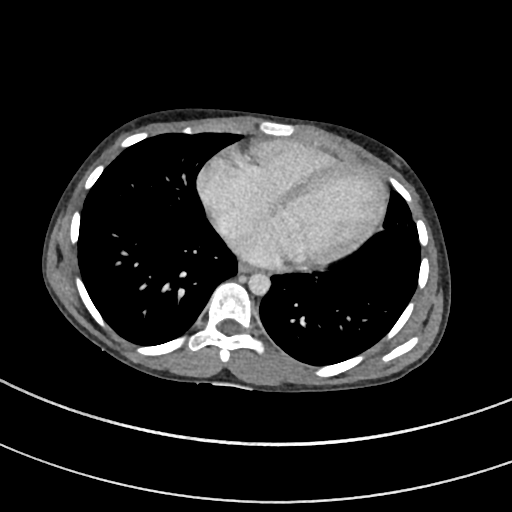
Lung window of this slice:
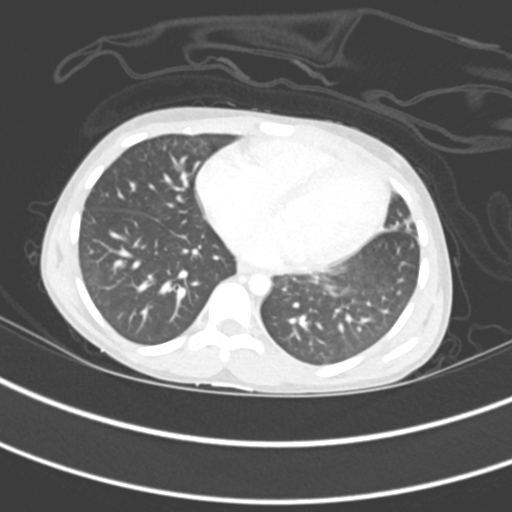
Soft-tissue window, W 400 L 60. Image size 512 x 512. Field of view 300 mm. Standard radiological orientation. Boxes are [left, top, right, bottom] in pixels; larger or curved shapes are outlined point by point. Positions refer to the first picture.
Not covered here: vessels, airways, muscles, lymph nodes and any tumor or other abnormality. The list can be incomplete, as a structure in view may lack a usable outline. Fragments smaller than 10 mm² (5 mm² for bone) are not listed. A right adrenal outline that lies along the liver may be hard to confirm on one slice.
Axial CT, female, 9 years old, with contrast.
Structures:
Spinal canal: [218, 319, 242, 334]. Right lung at outline 161,134 238,136 208,157 195,176 195,195 203,217 235,257 236,271 214,287 203,308 180,335 162,343 143,345 123,337 94,304 80,270 78,238 84,203 102,173 127,148 with a hole 183,171 187,174 186,186 179,177 with a hole 144,281 149,285 139,292 137,287 with a hole 167,281 173,289 161,294 159,289 with a hole 179,285 186,289 186,294 176,306 175,290. Left lung: outline 394,192 409,209 419,245 417,283 407,304 383,336 351,357 322,365 293,357 270,336 260,317 260,305 272,286 272,278 284,274 309,274 317,282 320,273 329,272 385,230 388,204 with a hole 301,315 308,323 305,328 296,321 293,324 289,322 291,317. Heart: outline 263,137 301,140 336,158 359,162 370,168 380,179 386,197 383,215 370,234 343,256 314,266 264,268 238,256 210,221 198,193 196,178 203,165 224,148. The esophagus is at [237, 260, 257, 273]. The left nipple region is at [391, 154, 401, 169]. Bones at [70, 212, 79, 242]; outline 78,279 82,283 89,299 101,317 103,323 102,325 94,318 86,307 77,287 76,281; [85, 166, 102, 188]; [122, 133, 146, 146]; outline 180,338 183,339 181,344 167,353 158,355 146,355 138,351 139,348 156,346; outline 228,283 237,284 246,292 250,303 249,325 246,327 234,318 226,317 220,320 215,325 215,328 228,337 247,334 259,342 263,349 260,352 247,347 229,349 229,357 226,361 223,361 220,357 221,348 216,345 207,344 193,350 188,344 193,336 206,328 213,296 220,286; outline 265,122 290,126 292,128 292,131 288,135 275,135 272,133 267,133 261,127; outline 360,356 360,361 349,369 330,376 320,376 317,374 319,370 326,366 337,364; outline 412,338 417,338 417,341 409,350 387,361 383,359 384,356 395,348 404,344; outline 410,304 412,304 413,307 409,317 400,329 394,335 389,337 388,335 390,331; [390, 178, 410, 200]; [417, 220, 427, 245]; [419, 258, 428, 287]. Skin surface at outline 178,108 238,110 337,124 377,140 407,163 425,188 437,215 451,280 445,329 433,352 421,364 392,382 345,391 284,395 259,392 231,381 182,383 159,379 122,363 83,335 65,317 52,299 42,272 44,239 60,197 86,158 112,132 145,114.